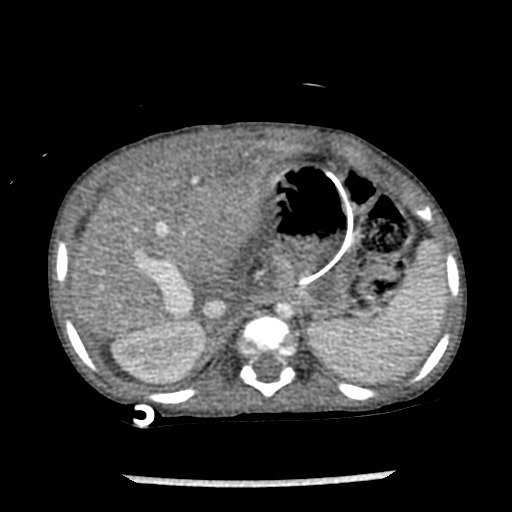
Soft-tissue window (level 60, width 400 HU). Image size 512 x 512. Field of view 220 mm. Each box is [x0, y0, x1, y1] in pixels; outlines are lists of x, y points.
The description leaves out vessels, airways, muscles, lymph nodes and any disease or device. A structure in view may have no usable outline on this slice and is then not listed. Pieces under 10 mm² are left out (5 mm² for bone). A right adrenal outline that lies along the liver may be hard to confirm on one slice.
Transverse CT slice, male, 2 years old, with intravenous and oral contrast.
Structures:
Spinal canal: [254, 352, 281, 377]
Liver: outline 248,137 306,142 316,145 318,150 281,157 263,173 260,184 263,221 234,257 224,277 201,303 205,322 193,318 170,319 119,333 104,347 96,345 73,316 68,286 83,229 98,202 124,178 164,155 208,142
Spleen: outline 430,239 436,242 442,255 446,293 439,329 422,359 405,376 385,384 355,383 332,371 315,351 307,334 308,327 320,319 353,320 379,312 398,293 418,246
Stomach: outline 283,161 317,162 327,166 338,176 351,202 354,231 344,274 343,310 339,314 313,311 301,303 286,286 270,254 263,202 264,179 272,167
Large intestine: outline 341,162 355,166 391,194 408,213 418,234 397,290 385,304 368,314 353,309 347,296 346,276 356,231 356,214 348,189 336,169
Right kidney: outline 175,320 194,320 206,333 205,346 198,361 182,379 169,384 149,383 127,372 112,356 110,346 117,337
Bones: [56, 243, 67, 280]; outline 68,322 76,331 87,356 94,368 89,366 80,357 72,345 67,332; [136, 405, 153, 419]; [151, 389, 193, 403]; outline 245,366 249,366 252,369 255,374 255,379 258,382 265,384 277,382 280,379 280,375 283,370 287,367 291,368 294,375 289,382 278,388 271,395 267,396 256,387 247,383 240,375 242,369; [244, 316, 293, 354]; [339, 384, 372, 399]; outline 446,335 447,344 437,363 424,376 419,379 416,379 416,377 419,375 436,346; [417, 207, 430, 219]; [447, 255, 458, 295]
Skin surface: outline 252,120 325,126 358,136 400,162 433,195 451,225 463,261 467,288 463,333 453,360 432,387 412,399 379,410 391,410 447,395 450,397 368,417 204,423 152,429 138,429 101,413 129,422 133,415 144,417 143,412 132,410 131,403 121,405 99,393 76,370 54,326 48,297 48,244 64,195 97,160 141,138 198,124